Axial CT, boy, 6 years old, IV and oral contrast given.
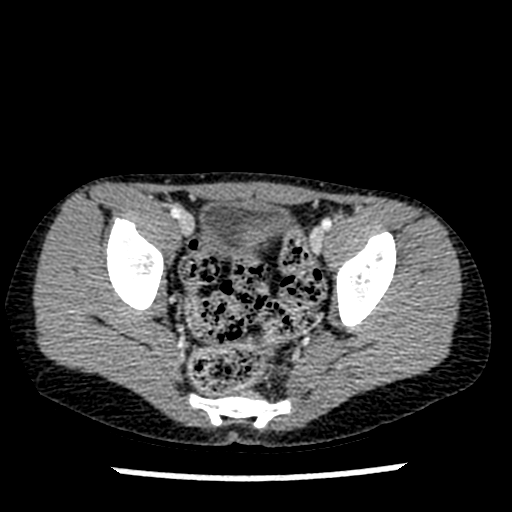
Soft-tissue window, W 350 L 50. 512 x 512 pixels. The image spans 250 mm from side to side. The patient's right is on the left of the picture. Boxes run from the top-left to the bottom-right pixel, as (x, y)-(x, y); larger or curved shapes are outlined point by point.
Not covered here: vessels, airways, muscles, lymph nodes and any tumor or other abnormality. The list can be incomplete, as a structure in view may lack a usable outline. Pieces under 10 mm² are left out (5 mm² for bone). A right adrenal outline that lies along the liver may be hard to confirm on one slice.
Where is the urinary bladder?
Outline (234, 201) (260, 202) (277, 206) (285, 211) (282, 226) (274, 241) (254, 255) (228, 255) (215, 246) (202, 229) (201, 218) (207, 207) (215, 203).
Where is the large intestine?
Outline (293, 227) (305, 239) (327, 281) (326, 300) (317, 321) (300, 337) (284, 343) (205, 342) (196, 339) (186, 326) (177, 269) (186, 248) (195, 241) (201, 241) (227, 258) (251, 258) (271, 249).
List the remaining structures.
Rectum: outline (213, 346) (251, 346) (255, 348) (261, 357) (259, 373) (244, 385) (222, 394) (214, 395) (200, 391) (189, 377) (188, 360) (196, 352)
Bones: outline (118, 218) (132, 222) (136, 231) (161, 254) (163, 260) (162, 274) (156, 294) (150, 305) (143, 310) (126, 303) (118, 295) (109, 278) (107, 245); outline (192, 394) (200, 398) (211, 400) (226, 397) (242, 397) (249, 400) (261, 400) (268, 404) (276, 404) (287, 400) (290, 404) (290, 408) (286, 413) (275, 415) (268, 420) (263, 427) (256, 427) (254, 425) (257, 419) (255, 415) (247, 417) (232, 417) (220, 414) (219, 418) (221, 423) (216, 425) (211, 422) (208, 413) (204, 409) (192, 406) (189, 399); outline (384, 232) (391, 235) (395, 248) (395, 264) (391, 281) (375, 307) (361, 322) (347, 326) (339, 314) (338, 273) (347, 261) (366, 246) (372, 236)
Skin surface: outline (212, 171) (287, 174) (385, 190) (414, 198) (435, 211) (469, 250) (485, 289) (491, 320) (491, 344) (479, 376) (462, 391) (365, 433) (325, 443) (282, 448) (210, 447) (160, 441) (98, 423) (45, 396) (20, 354) (5, 306) (14, 268) (37, 224) (63, 197) (97, 178) (130, 173)